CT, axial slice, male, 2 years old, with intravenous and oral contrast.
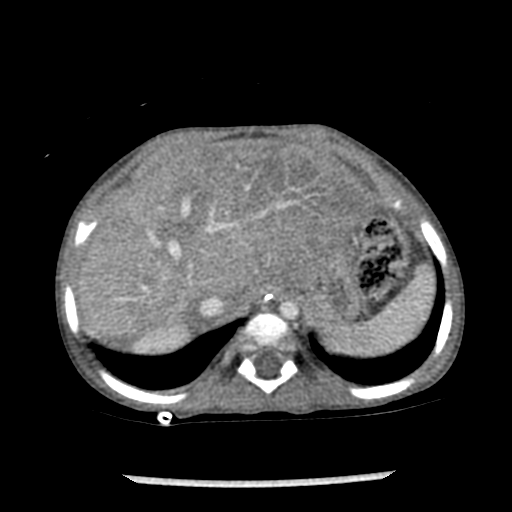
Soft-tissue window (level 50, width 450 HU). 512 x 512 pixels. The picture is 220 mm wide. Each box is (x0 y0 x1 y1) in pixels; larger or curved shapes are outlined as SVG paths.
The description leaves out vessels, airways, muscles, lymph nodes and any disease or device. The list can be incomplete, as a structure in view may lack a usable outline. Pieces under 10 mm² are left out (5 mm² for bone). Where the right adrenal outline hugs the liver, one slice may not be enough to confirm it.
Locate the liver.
Outline M249 137L275 138L321 150L340 161L369 189L367 206L341 254L302 289L278 283L262 285L237 315L202 332H195L184 322L163 323L137 337L126 351L89 335L78 316L75 281L78 263L108 205L134 182L188 146Z.
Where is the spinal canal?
At (254 350 281 374).
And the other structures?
Right lung: outline M235 320H241V323L207 366L188 383L167 389H145L124 381L102 364L91 346L93 343L123 354L161 356L175 352L202 334Z
Right kidney: (130 324 193 354)
Esophagus: (258 288 277 305)
Stomach: outline M342 257L347 259L351 279L358 297V314L355 319L350 321H317L305 307L302 297L317 278L332 263Z
Left lung: outline M439 277L443 286V309L435 342L423 362L406 375L393 381L374 385L356 383L334 372L312 350L309 337L311 334L329 355L340 357L371 359L386 356L401 349L414 340L428 322L436 299Z
Spleen: outline M425 261L431 264L434 271L435 294L427 319L409 342L378 356L342 355L326 349L317 335L319 325L329 322L357 323L377 315L406 287L417 266Z
Large intestine: outline M375 212H384L398 220L411 236L413 250L405 274L398 285L377 301L364 302L360 299L354 281L353 267L358 253V231L366 216Z
Bones: (65 287 77 331); (75 222 96 244); outline M102 373L107 374L115 380L127 386L143 392L162 396H175L179 394H184V396L181 399L172 403L163 404L140 401L125 396L113 389L107 384L102 376Z; outline M245 359H248L251 362L255 370L254 376L261 380L269 381L276 380L279 378L282 374L281 369L288 360L293 363L296 368V371L271 391L266 392L239 372L238 369Z; (246 314 286 342); outline M404 380L412 381L404 389L396 393L382 397L362 398L354 395L351 391L352 389H365L383 386Z; (394 202 399 207); (421 222 445 264); (436 303 451 353)
Skin surface: outline M250 124H319L338 130L392 164L425 199L449 241L463 294V329L459 345L451 364L434 383L402 399L365 409L177 417L168 411L145 413L117 403L95 389L76 368L60 333L54 280L64 231L84 193L119 158L159 134L192 126L241 127Z